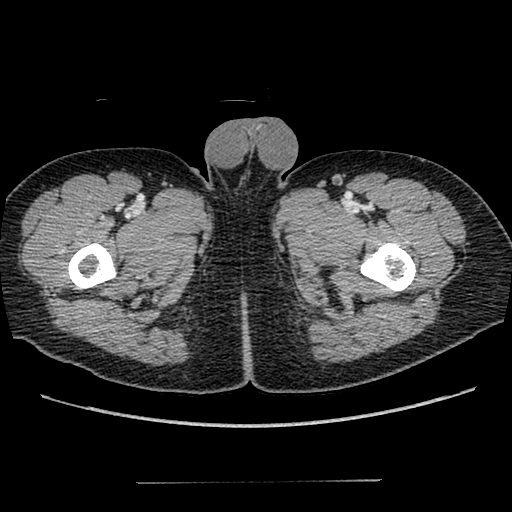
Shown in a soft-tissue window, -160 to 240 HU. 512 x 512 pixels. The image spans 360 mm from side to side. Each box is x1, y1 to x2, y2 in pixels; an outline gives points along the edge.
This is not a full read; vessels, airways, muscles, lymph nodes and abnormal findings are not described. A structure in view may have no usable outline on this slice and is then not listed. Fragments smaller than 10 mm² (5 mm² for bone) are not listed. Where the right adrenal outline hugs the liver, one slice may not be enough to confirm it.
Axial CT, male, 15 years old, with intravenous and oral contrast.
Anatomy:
| Structure | Location |
|---|---|
| Gonad (testis) | outline [263, 116, 280, 118, 294, 134, 298, 150, 295, 161, 290, 167, 275, 170, 265, 166, 254, 146, 243, 160, 233, 167, 221, 168, 209, 162, 204, 147, 209, 134, 216, 127, 230, 120] |
| Bones | outline [92, 243, 98, 243, 106, 249, 111, 257, 115, 276, 93, 286, 81, 288, 71, 280, 67, 268, 73, 255, 78, 250]; outline [385, 243, 396, 244, 409, 255, 414, 263, 416, 270, 414, 278, 402, 290, 391, 289, 364, 275, 360, 270, 361, 265] |
| Skin surface | outline [260, 116, 281, 118, 292, 131, 297, 152, 303, 160, 345, 150, 385, 150, 425, 158, 465, 181, 510, 234, 510, 295, 500, 320, 464, 343, 408, 371, 362, 387, 316, 395, 271, 395, 251, 387, 216, 395, 166, 395, 129, 389, 56, 361, 14, 333, 1, 295, 0, 239, 4, 207, 20, 182, 56, 158, 100, 148, 154, 148, 200, 166, 204, 161, 206, 141, 218, 126, 230, 120] |